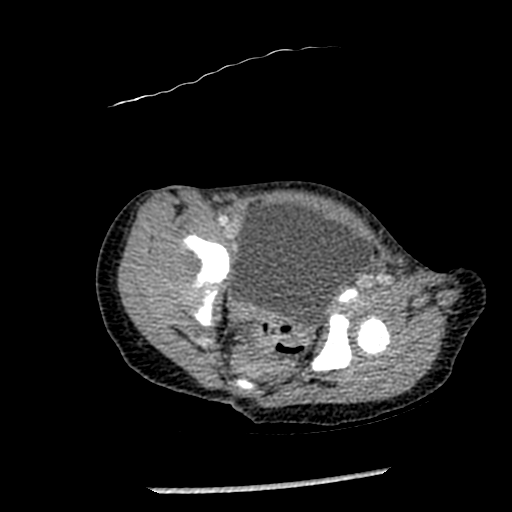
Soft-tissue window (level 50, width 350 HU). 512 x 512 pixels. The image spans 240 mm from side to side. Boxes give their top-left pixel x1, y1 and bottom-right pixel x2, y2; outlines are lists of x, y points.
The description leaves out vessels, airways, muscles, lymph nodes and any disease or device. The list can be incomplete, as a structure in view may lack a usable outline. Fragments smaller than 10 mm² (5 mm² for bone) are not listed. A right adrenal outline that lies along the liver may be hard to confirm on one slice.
Transverse CT slice, girl, 2 years old, with intravenous and oral contrast.
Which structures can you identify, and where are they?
| Organ or tissue | Where |
|---|---|
| Rectum | outline [242, 303, 252, 303, 275, 316, 312, 327, 314, 340, 311, 352, 299, 371, 288, 380, 272, 384, 241, 377, 230, 369, 225, 343, 226, 325, 231, 308] |
| Urinary bladder | outline [266, 204, 321, 214, 353, 230, 369, 245, 369, 256, 361, 272, 339, 289, 318, 317, 311, 321, 288, 317, 237, 295, 231, 289, 230, 277, 242, 217, 247, 210] |
| Left proximal femur | outline [368, 315, 374, 315, 378, 317, 385, 323, 389, 330, 389, 341, 386, 347, 377, 353, 370, 353, 365, 351, 361, 348, 359, 344, 360, 328, 365, 317] |
| Other bones | outline [193, 235, 203, 240, 217, 243, 225, 248, 228, 255, 229, 269, 225, 277, 219, 281, 210, 282, 208, 280, 205, 280, 203, 282, 200, 282, 198, 280, 198, 275, 202, 271, 203, 262, 198, 254, 185, 241, 189, 236]; x1=196 y1=291 x2=215 y2=324; x1=241 y1=381 x2=250 y2=387; outline [334, 314, 343, 316, 349, 323, 346, 328, 346, 336, 348, 339, 351, 357, 349, 363, 344, 367, 316, 370, 313, 368, 312, 363, 321, 353, 325, 343, 328, 340, 328, 335, 330, 332, 330, 318]; x1=339 y1=289 x2=356 y2=301 |
| Outer skin contour | outline [279, 180, 309, 181, 339, 190, 366, 207, 406, 250, 423, 263, 437, 269, 467, 270, 479, 278, 485, 291, 483, 308, 449, 376, 435, 391, 411, 405, 362, 421, 331, 426, 262, 424, 225, 405, 153, 383, 123, 358, 106, 329, 96, 294, 96, 265, 100, 248, 122, 208, 137, 195, 164, 186, 213, 187] |